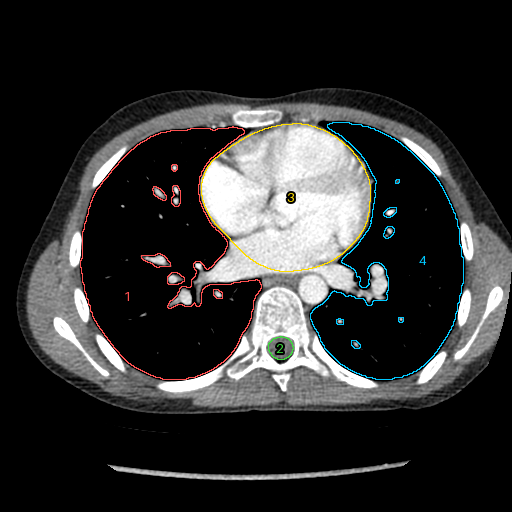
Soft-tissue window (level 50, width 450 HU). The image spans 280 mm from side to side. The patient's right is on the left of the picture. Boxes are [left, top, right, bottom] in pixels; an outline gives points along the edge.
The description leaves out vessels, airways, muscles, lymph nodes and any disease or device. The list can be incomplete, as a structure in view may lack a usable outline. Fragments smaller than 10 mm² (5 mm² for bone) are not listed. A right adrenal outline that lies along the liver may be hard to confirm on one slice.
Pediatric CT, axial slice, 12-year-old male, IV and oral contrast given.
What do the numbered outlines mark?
1: right lung
2: spinal canal
3: heart
4: left lung
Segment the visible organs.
- Right lung: outline 232,126 242,128 244,133 209,160 198,185 203,210 226,239 227,246 208,269 196,261 191,286 182,286 167,306 190,306 194,302 198,306 202,289 209,284 257,279 261,288 253,301 247,327 223,362 186,379 155,377 134,367 119,354 90,311 80,267 82,231 88,208 96,189 111,170 131,149 150,136 170,130 214,130 with a hole 174,185 180,191 177,206 171,202 with a hole 154,186 164,193 164,200 153,193 with a hole 158,253 167,259 169,266 157,267 141,257 with a hole 172,272 184,280 169,284 167,277
- Heart: outline 292,123 323,129 347,145 368,176 370,201 363,230 342,254 316,267 279,271 250,259 214,223 202,200 201,182 210,162 231,145 264,128
- Spinal canal: [268, 336, 293, 359]
- Esophagus: [277, 275, 297, 283]
- Left lung: outline 332,122 368,126 400,142 434,174 457,219 463,283 453,325 434,355 419,369 402,377 375,379 340,364 324,348 310,319 312,310 334,290 346,296 363,298 368,305 373,300 387,298 388,278 380,263 374,262 368,267 369,284 361,287 355,271 341,262 370,225 376,181 361,155 327,127 with a hole 390,207 395,207 396,211 387,217 383,213 with a hole 388,226 394,231 386,238 383,234
- Skeleton: outline 55,317 60,317 70,327 76,339 85,352 101,368 107,371 108,374 106,376 99,372 92,365 84,353 76,345 68,339 61,336 56,331 53,324; [69, 232, 81, 266]; [74, 289, 88, 321]; outline 122,148 125,148 125,150 104,177 95,186 92,185 93,179 97,171; outline 98,335 101,336 118,355 123,364 123,370 117,368 101,350 96,339; outline 222,366 219,376 213,382 201,388 182,392 170,392 159,387 159,385 164,382 175,382 198,378; outline 276,287 285,288 298,295 309,339 307,349 327,371 326,375 322,374 321,370 306,365 297,365 284,370 256,367 237,379 228,374 230,366 250,352 248,349 231,359 244,336 249,344 252,341 258,301 265,292 with a hole 276,335 284,335 294,341 293,355 283,364 276,363 266,351 268,340; [234, 107, 278, 127]; [273, 374, 289, 390]; outline 314,337 317,338 324,351 338,365 353,374 373,382 375,385 373,387 367,388 358,387 338,378 333,373 331,368 313,350 312,344; outline 403,138 406,138 413,142 429,154 437,164 440,173 437,174 405,143; outline 441,352 445,353 445,357 437,371 427,381 422,383 418,382 420,374 424,368; outline 496,286 498,286 502,290 502,298 500,302 484,319 485,328 476,334 466,352 461,357 456,359 454,356 455,354 466,345 473,335 476,325 483,316 486,309 488,296 492,289; [458, 290, 470, 325]; [461, 223, 473, 259]
- Outer skin contour: outline 316,88 349,88 381,94 426,116 456,147 510,229 510,301 493,350 479,374 446,402 423,409 157,414 123,409 100,401 50,371 36,357 22,334 16,308 17,289 30,248 86,139 120,108 164,92 203,90 272,97